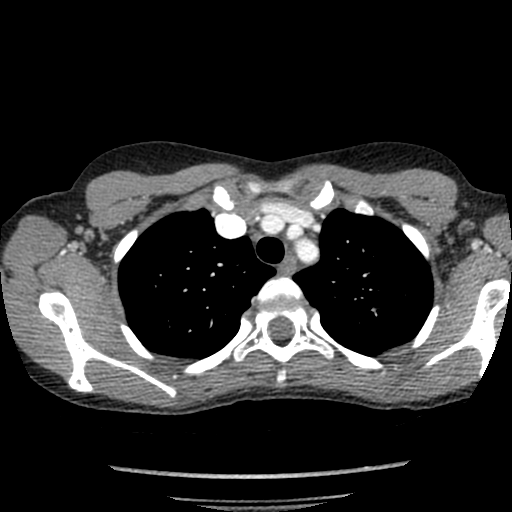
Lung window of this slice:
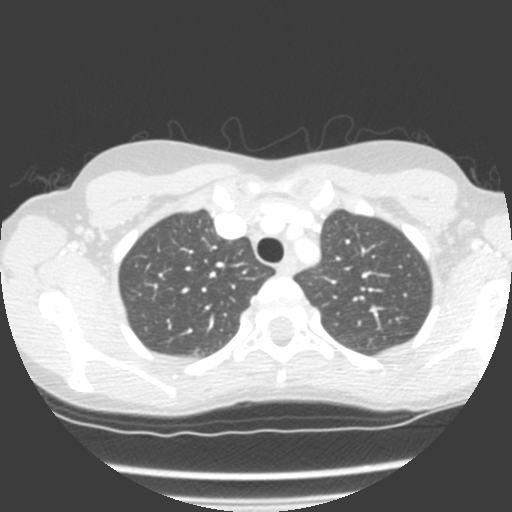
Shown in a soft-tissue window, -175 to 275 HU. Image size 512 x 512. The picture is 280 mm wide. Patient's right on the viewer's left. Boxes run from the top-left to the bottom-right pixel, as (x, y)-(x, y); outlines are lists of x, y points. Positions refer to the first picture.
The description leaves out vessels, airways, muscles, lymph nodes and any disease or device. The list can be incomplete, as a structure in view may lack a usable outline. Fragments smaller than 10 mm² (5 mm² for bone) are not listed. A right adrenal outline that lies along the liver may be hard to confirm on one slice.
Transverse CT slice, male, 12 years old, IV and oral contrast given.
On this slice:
Spinal canal: outline (279, 317) (287, 319) (292, 327) (291, 334) (284, 339) (277, 339) (270, 332) (271, 322)
Right lung: outline (202, 209) (209, 214) (220, 237) (226, 240) (246, 237) (257, 257) (274, 273) (250, 298) (248, 307) (239, 317) (237, 331) (222, 347) (205, 356) (159, 353) (148, 348) (128, 322) (118, 285) (120, 264) (151, 226) (172, 214)
Left lung: outline (335, 210) (378, 218) (395, 227) (421, 255) (431, 276) (431, 305) (417, 332) (410, 339) (372, 355) (336, 340) (324, 328) (320, 311) (311, 304) (294, 278) (320, 261) (322, 226)
Esophagus: (281, 256)-(296, 274)
Skeleton: outline (52, 292) (59, 292) (68, 299) (76, 315) (82, 337) (88, 345) (109, 358) (141, 370) (172, 388) (175, 394) (171, 396) (165, 390) (129, 369) (96, 358) (88, 359) (83, 367) (84, 376) (91, 385) (91, 390) (81, 391) (73, 388) (69, 384) (73, 363) (63, 334) (59, 326) (45, 317) (39, 308) (40, 296) (44, 293); outline (132, 231) (136, 231) (137, 233) (134, 241) (122, 257) (116, 261) (114, 259) (114, 253) (116, 248) (119, 243); outline (122, 325) (129, 328) (141, 345) (151, 356) (150, 358) (143, 357) (134, 351) (122, 331); outline (298, 307) (305, 312) (306, 328) (316, 337) (323, 339) (310, 326) (310, 321) (316, 312) (319, 316) (319, 324) (337, 344) (372, 358) (381, 366) (361, 368) (353, 364) (344, 353) (325, 339) (324, 341) (333, 351) (331, 357) (327, 357) (316, 349) (303, 349) (283, 362) (258, 348) (249, 351) (237, 361) (232, 349) (227, 357) (212, 368) (199, 373) (189, 373) (185, 370) (225, 347) (238, 333) (242, 318) (251, 325) (247, 334) (249, 336) (256, 329) (256, 316) (263, 310) (294, 311) with a hole (278, 313) (288, 317) (295, 327) (292, 340) (282, 348) (271, 341) (266, 330) (268, 321); (213, 186)-(233, 207); outline (256, 179) (263, 180) (270, 185) (273, 182) (285, 179) (289, 182) (289, 189) (284, 193) (270, 190) (266, 194) (255, 195) (252, 193) (250, 186) (251, 183); outline (280, 278) (288, 278) (291, 280) (299, 289) (300, 296) (296, 298) (293, 296) (287, 297) (283, 294) (280, 294) (272, 299) (264, 301) (260, 300) (258, 298) (258, 295) (265, 284) (271, 280) (277, 280); (278, 370)-(285, 381); outline (327, 181) (330, 183) (333, 190) (333, 197) (330, 202) (319, 208) (311, 206) (310, 203) (320, 193); (355, 201)-(372, 213); outline (404, 225) (415, 228) (421, 234) (428, 248) (427, 256) (404, 232) (402, 227); outline (435, 306) (438, 307) (438, 314) (436, 316) (431, 331) (421, 344) (414, 347) (413, 346) (416, 337) (428, 318) (430, 312); outline (500, 279) (508, 282) (509, 290) (505, 304) (494, 316) (494, 345) (482, 373) (480, 371) (482, 357) (479, 350) (473, 346) (464, 346) (436, 362) (427, 365) (435, 355) (462, 339) (472, 324) (475, 306) (481, 289) (487, 283)
Outer skin contour: outline (149, 141) (178, 142) (264, 160) (291, 158) (369, 142) (404, 142) (443, 154) (473, 184) (500, 197) (510, 212) (510, 302) (493, 352) (472, 391) (454, 405) (432, 410) (383, 410) (334, 401) (274, 399) (244, 401) (183, 415) (147, 415) (82, 407) (43, 388) (22, 359) (1, 301) (1, 224) (33, 198) (67, 187) (101, 154) (120, 146)